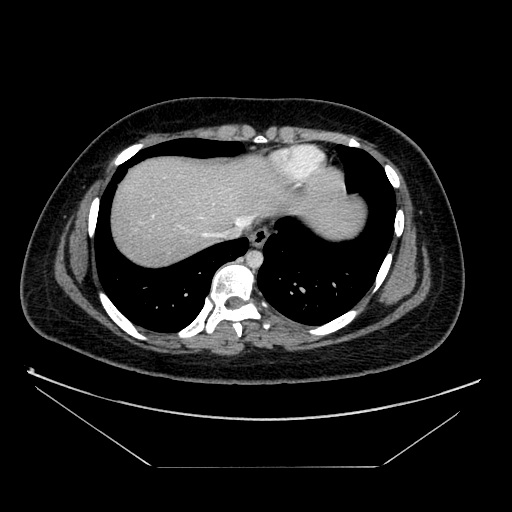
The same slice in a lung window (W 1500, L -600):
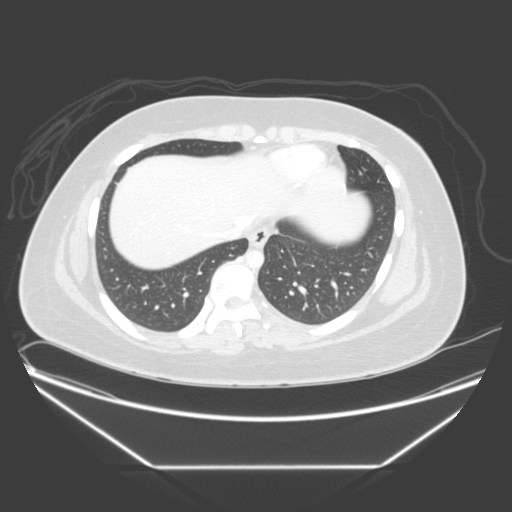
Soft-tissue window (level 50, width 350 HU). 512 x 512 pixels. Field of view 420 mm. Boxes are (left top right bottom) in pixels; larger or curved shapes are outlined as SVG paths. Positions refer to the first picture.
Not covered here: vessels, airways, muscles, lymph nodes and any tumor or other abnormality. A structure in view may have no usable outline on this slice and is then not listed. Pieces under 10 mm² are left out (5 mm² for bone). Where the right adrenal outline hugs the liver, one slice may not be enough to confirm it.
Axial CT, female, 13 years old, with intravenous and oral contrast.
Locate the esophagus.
Outline M263 227L267 228L269 233L268 236L261 247H255L250 243V235L254 230Z.
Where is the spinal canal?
Outline M230 297H240L243 302L242 305L239 307H231L228 304V299Z.
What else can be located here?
Right lung: outline M180 138L239 142L242 149L232 155L210 157L152 155L131 165L115 184L109 206V233L115 248L132 264L149 270L167 268L207 248L239 238L247 240V248L242 255L222 263L214 271L203 304L192 320L177 331H156L130 320L105 291L96 265V224L100 201L118 167L141 150Z
Left lung: outline M338 145L363 150L383 169L395 196L393 233L375 278L359 300L340 315L324 323L310 325L288 317L267 300L258 286V271L264 262V245L278 232L276 224L283 218L293 220L328 244L351 242L366 229L370 205L359 191L346 188V169L338 153Z with a hole M299 285L306 289L304 294L297 288Z
Heart: outline M304 143L318 145L327 157V165L334 166L343 173L345 185L343 195L323 198L314 197L289 184L276 172L270 163L269 154L284 146Z
Liver: outline M248 155H261L284 184L308 198L325 201L358 195L367 210L361 230L344 240H330L299 217L275 215L256 221L236 237L217 241L158 267L133 261L117 246L111 230L114 196L135 165L158 157L220 164Z
Bones: outline M96 198L98 200L97 216L95 220V227L92 234L90 235L88 231V218L92 202Z; outline M102 294L129 321L135 330L144 337L143 339L131 335L121 328L111 318L103 306L100 297Z; outline M137 144H141V147L134 154L118 164L115 162L117 157L124 150Z; outline M206 298L208 299L212 307L203 321V328L192 336L182 337L179 333L197 317L204 307Z; outline M229 265H241L247 268L251 272L253 278L248 299L245 300L237 295H231L223 303L224 306L227 309L233 310L250 303L259 314L258 318H245L238 321L241 325V334L239 336L233 326L237 322L231 319L220 320L210 333L206 329L208 319L216 307L211 296L214 278L222 268Z; (255 136 266 141); outline M350 311L354 312V316L349 322L340 328L329 333L320 335L313 334L311 332V330H315Z; (349 139 358 146); outline M388 254L391 255V261L387 273L379 286L374 290L376 286V277Z; outline M387 165L396 173L399 180L398 186H394L388 178L385 168Z; outline M400 210L403 214V229L401 233L398 235L395 231L394 223L396 215Z
Skin surface: outline M194 96L310 98L336 102L390 124L419 146L433 166L451 207L465 272L459 314L451 331L435 350L404 367L354 379L301 385L228 387L182 383L111 367L57 345L32 328L20 301L22 265L38 218L61 178L81 152L121 118L159 102Z